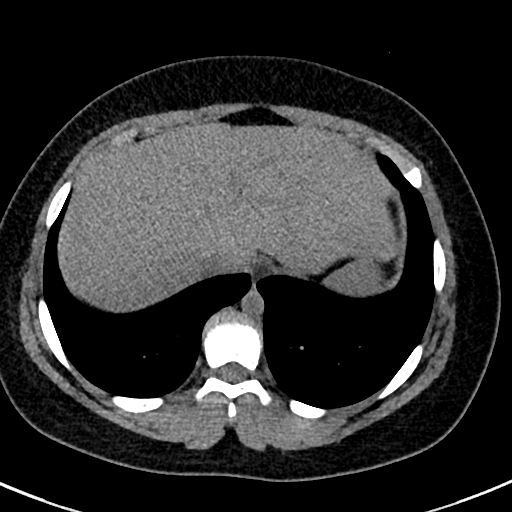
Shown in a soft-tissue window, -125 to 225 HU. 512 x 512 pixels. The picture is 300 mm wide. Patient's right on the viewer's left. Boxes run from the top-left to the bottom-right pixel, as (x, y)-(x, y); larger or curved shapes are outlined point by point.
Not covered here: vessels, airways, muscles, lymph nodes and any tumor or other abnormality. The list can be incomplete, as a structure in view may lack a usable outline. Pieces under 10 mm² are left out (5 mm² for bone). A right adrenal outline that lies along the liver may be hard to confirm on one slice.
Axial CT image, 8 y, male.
Outlined structures:
The right lung is at outline (58, 219) (55, 259) (61, 281) (76, 302) (96, 314) (135, 314) (217, 276) (246, 274) (249, 277) (249, 288) (236, 301) (220, 307) (206, 319) (201, 328) (195, 362) (189, 374) (174, 389) (156, 397) (119, 395) (95, 385) (70, 360) (44, 296) (46, 243). Liver at outline (204, 124) (309, 127) (335, 134) (365, 149) (390, 186) (385, 208) (397, 235) (393, 257) (379, 261) (342, 256) (321, 271) (305, 273) (263, 254) (244, 270) (222, 271) (202, 277) (149, 305) (127, 311) (107, 309) (76, 296) (60, 270) (58, 240) (70, 196) (78, 183) (96, 163) (126, 146) (168, 130). Vertebral canal: (218, 362)-(247, 383). Esophagus at (254, 258)-(273, 274). The left lung is at outline (381, 156) (395, 165) (425, 205) (433, 239) (433, 298) (429, 318) (417, 344) (384, 385) (354, 403) (317, 407) (291, 397) (280, 386) (268, 364) (264, 350) (266, 304) (257, 284) (269, 276) (286, 276) (316, 284) (350, 300) (369, 300) (396, 289) (406, 267) (408, 216) (400, 189) (378, 162). Spleen at (328, 264)-(384, 295). Bone: outline (40, 302) (43, 302) (47, 308) (51, 322) (68, 366) (63, 364) (58, 359) (48, 345) (43, 334) (38, 312); outline (66, 183) (69, 183) (69, 190) (67, 195) (57, 216) (51, 224) (48, 225) (46, 223) (46, 218) (50, 204) (57, 192); (114, 397)-(161, 412); outline (211, 377) (232, 385) (248, 380) (257, 380) (266, 392) (269, 400) (264, 404) (262, 403) (260, 397) (256, 393) (248, 391) (230, 398) (223, 392) (215, 390) (209, 391) (200, 398) (198, 398) (196, 396) (198, 391); (204, 324)-(260, 369); (228, 403)-(235, 416); (290, 401)-(323, 418); outline (418, 346) (421, 347) (421, 355) (412, 372) (393, 391) (383, 397) (380, 397) (382, 392) (402, 367) (412, 352); (404, 167)-(421, 187); (434, 241)-(445, 289). Body surface (skin) at outline (233, 54) (310, 60) (389, 89) (415, 107) (435, 127) (473, 190) (497, 262) (501, 297) (497, 334) (483, 378) (461, 419) (441, 440) (416, 455) (360, 473) (311, 481) (152, 473) (96, 459) (46, 437) (20, 415) (1, 390) (1, 212) (35, 159) (83, 107) (114, 86) (172, 62).